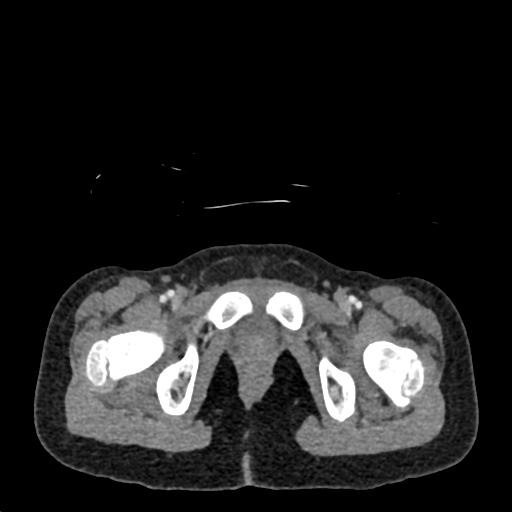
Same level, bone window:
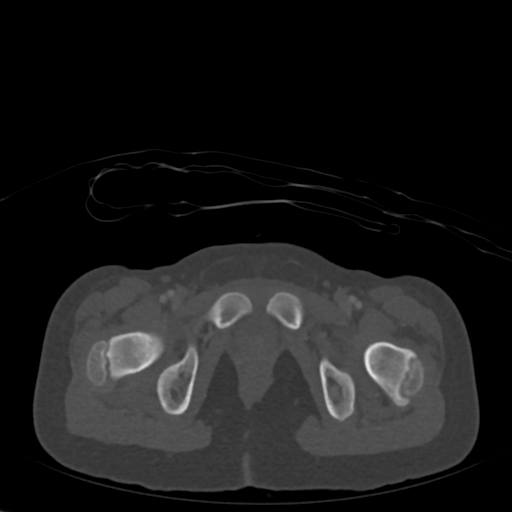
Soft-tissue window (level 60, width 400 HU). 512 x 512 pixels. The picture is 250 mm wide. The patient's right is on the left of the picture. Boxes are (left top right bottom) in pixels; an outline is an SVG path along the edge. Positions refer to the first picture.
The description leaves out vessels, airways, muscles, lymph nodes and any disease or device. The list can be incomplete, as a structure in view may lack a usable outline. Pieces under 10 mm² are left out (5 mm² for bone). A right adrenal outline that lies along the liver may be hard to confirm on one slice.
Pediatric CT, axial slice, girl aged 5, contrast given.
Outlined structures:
| Label | Position |
|---|---|
| Right proximal femur | outline M133 331L148 332L159 336L163 342L160 355L145 368L118 379L110 377V363L107 362L105 364L106 376L104 382L101 385L92 383L86 373V359L91 347L98 341L107 342L113 336Z; 6.8 cm² |
| Urinary bladder | (236 315 278 350); 2.9 cm² |
| Rectum | (242 362 264 392); 1.3 cm² |
| Left proximal femur | outline M379 341L411 349L421 363L422 385L414 394L409 396V401L405 405L396 404L373 379L366 368L364 353L369 345Z; 6.3 cm² |
| Other bones | (156 345 198 415); (207 292 251 328); (266 292 302 329); (319 358 355 421) |
| Skin surface | outline M241 243L290 244L346 268L387 277L420 278L439 288L458 311L471 351L478 424L468 452L446 469L390 485L361 490L297 491L151 489L82 473L54 458L36 432L34 394L46 329L65 291L79 278L99 268H155L200 250Z |